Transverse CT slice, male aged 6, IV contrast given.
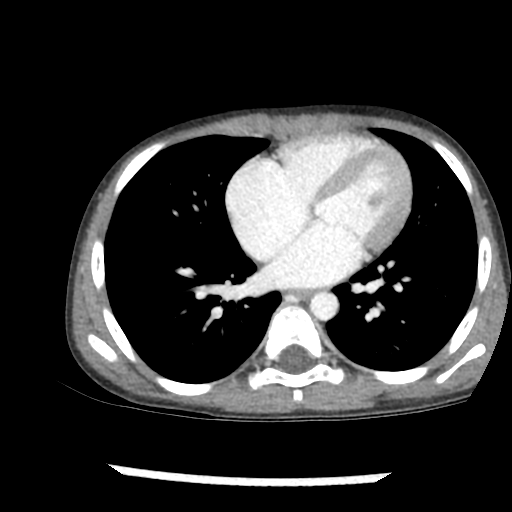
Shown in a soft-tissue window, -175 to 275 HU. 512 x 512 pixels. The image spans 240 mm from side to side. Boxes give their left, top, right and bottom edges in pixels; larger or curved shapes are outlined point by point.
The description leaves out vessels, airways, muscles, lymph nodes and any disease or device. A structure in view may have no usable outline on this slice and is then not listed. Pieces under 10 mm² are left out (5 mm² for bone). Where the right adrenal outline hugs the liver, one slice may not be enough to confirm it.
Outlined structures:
Right lung at outline (207, 136) (260, 138) (267, 144) (240, 163) (227, 180) (223, 192) (229, 227) (255, 270) (240, 283) (233, 282) (235, 270) (228, 279) (210, 283) (201, 281) (196, 269) (189, 265) (171, 269) (178, 276) (196, 281) (182, 289) (183, 294) (191, 293) (194, 300) (206, 300) (209, 296) (217, 298) (199, 334) (224, 315) (225, 302) (232, 302) (237, 311) (238, 303) (247, 298) (263, 298) (276, 292) (280, 299) (269, 316) (263, 336) (232, 371) (210, 381) (191, 383) (159, 373) (134, 348) (110, 304) (104, 257) (112, 215) (128, 183) (163, 150); 59.8 cm². Heart: outline (338, 132) (374, 136) (400, 155) (410, 177) (409, 211) (394, 237) (380, 249) (366, 249) (361, 265) (345, 278) (323, 287) (279, 288) (266, 277) (259, 262) (244, 249) (236, 236) (225, 200) (228, 184) (236, 172) (255, 156) (266, 156) (295, 138); 48.4 cm². The spinal canal is at left=278, top=344, right=312, bottom=374. Esophagus: left=287, top=289, right=314, bottom=301. Left lung at outline (380, 130) (410, 136) (439, 155) (463, 187) (475, 226) (477, 264) (469, 304) (449, 338) (428, 359) (406, 369) (377, 369) (358, 363) (342, 352) (328, 334) (328, 323) (340, 313) (336, 287) (346, 284) (352, 296) (373, 296) (388, 284) (400, 294) (404, 290) (403, 285) (414, 279) (410, 275) (402, 275) (389, 282) (385, 273) (398, 260) (393, 257) (384, 263) (376, 262) (406, 225) (414, 202) (412, 170) (402, 152) (378, 134) with a hole (375, 298) (387, 311) (367, 324) (363, 314) (371, 305) (369, 300); left=351, top=264, right=378, bottom=282; 40.2 cm². The bones are at left=88, top=334, right=116, bottom=361; left=91, top=241, right=103, bottom=288; outline (104, 309) (106, 309) (112, 315) (123, 332) (131, 348) (135, 359) (134, 360) (130, 359) (119, 348) (111, 336) (104, 320); outline (156, 144) (162, 144) (162, 146) (133, 174) (119, 191) (116, 192) (116, 184) (127, 165) (137, 155); outline (158, 378) (183, 384) (208, 384) (210, 388) (206, 392) (198, 395) (181, 395) (166, 389) (158, 382); outline (318, 364) (325, 364) (335, 370) (340, 369) (343, 373) (343, 378) (339, 383) (332, 383) (326, 380) (318, 380) (298, 387) (285, 386) (281, 383) (276, 382) (263, 384) (254, 389) (249, 383) (250, 377) (258, 372) (263, 371) (266, 368) (273, 368) (288, 374) (297, 375) (310, 370); left=266, top=306, right=321, bottom=359; left=293, top=390, right=302, bottom=400; left=374, top=367, right=426, bottom=384; outline (435, 142) (451, 152) (463, 166) (471, 184) (470, 192) (466, 189) (448, 163) (436, 149) (434, 146); outline (479, 343) (481, 343) (485, 347) (485, 351) (480, 356) (472, 358) (460, 365) (441, 383) (438, 383) (436, 381) (439, 375) (450, 369) (475, 345); outline (474, 308) (477, 309) (477, 314) (469, 333) (459, 347) (455, 351) (450, 353) (449, 346) (454, 333) (465, 316); left=478, top=237, right=492, bottom=291. The skin surface is at outline (315, 104) (371, 105) (411, 114) (452, 138) (479, 172) (510, 246) (510, 303) (491, 354) (471, 391) (451, 405) (399, 415) (331, 421) (232, 421) (133, 403) (98, 385) (82, 369) (70, 349) (65, 312) (69, 269) (78, 230) (94, 192) (108, 171) (137, 144) (188, 120) (231, 110).